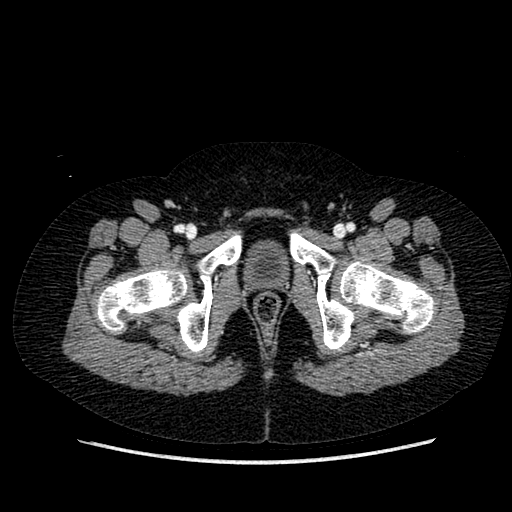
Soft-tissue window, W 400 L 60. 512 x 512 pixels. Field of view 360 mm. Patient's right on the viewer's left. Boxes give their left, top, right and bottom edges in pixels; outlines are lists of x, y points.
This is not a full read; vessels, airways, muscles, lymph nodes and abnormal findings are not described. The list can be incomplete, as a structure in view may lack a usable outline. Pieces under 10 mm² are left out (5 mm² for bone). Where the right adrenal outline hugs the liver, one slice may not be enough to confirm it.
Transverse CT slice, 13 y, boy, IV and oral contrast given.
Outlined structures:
| Label | Position |
|---|---|
| Right proximal femur | outline (160, 269) (175, 269) (183, 275) (186, 281) (186, 292) (182, 298) (170, 305) (145, 311) (121, 311) (117, 315) (123, 325) (121, 329) (112, 331) (106, 328) (101, 323) (97, 313) (98, 298) (102, 290) (112, 284) |
| Urinary bladder | outline (262, 239) (276, 240) (283, 247) (287, 255) (289, 277) (284, 284) (265, 282) (246, 283) (243, 281) (243, 269) (247, 254) (252, 245) (256, 241) |
| Rectum | outline (264, 292) (272, 292) (281, 300) (276, 321) (271, 326) (264, 325) (258, 321) (254, 314) (252, 306) (253, 298) (258, 294) |
| Left proximal femur | outline (354, 262) (362, 262) (388, 276) (410, 282) (421, 288) (433, 299) (433, 312) (430, 320) (419, 330) (406, 333) (402, 329) (404, 318) (400, 314) (344, 301) (339, 290) (340, 278) |
| Other bones | outline (233, 236) (239, 237) (239, 256) (231, 264) (218, 264) (208, 275) (211, 283) (212, 299) (207, 322) (207, 343) (200, 350) (193, 351) (182, 339) (178, 314) (182, 308) (191, 303) (197, 304) (202, 300) (204, 283) (201, 278) (203, 272) (200, 264) (213, 250); outline (293, 234) (298, 234) (314, 244) (333, 260) (324, 287) (325, 297) (329, 301) (334, 300) (338, 302) (353, 314) (349, 327) (349, 337) (337, 348) (331, 349) (324, 342) (324, 329) (316, 297) (319, 274) (311, 262) (300, 263) (292, 256) (290, 249) |
| Skin surface | outline (230, 142) (314, 144) (339, 154) (372, 174) (439, 188) (469, 208) (492, 234) (511, 270) (510, 295) (499, 332) (479, 377) (432, 411) (370, 435) (313, 445) (262, 443) (218, 446) (170, 441) (127, 429) (78, 405) (35, 375) (24, 362) (16, 344) (12, 314) (26, 262) (51, 222) (68, 205) (91, 190) (129, 178) (160, 176) (200, 150) |